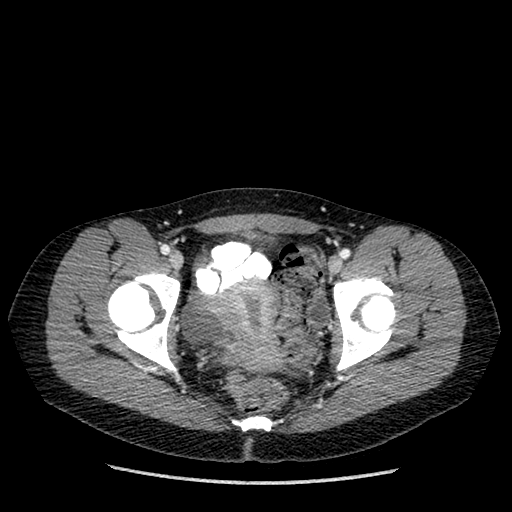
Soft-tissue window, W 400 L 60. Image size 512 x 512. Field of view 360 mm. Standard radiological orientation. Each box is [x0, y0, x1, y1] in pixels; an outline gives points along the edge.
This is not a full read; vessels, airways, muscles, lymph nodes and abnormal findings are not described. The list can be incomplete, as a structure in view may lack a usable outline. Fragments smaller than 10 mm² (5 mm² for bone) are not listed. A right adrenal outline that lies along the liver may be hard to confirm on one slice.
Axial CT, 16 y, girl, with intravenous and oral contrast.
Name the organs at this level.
Small intestine, large intestine, urinary bladder, rectum, uterus and cervix, gonads (ovaries), right femoral head and left femoral head.
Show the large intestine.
Outline 288,242 312,248 319,256 323,267 323,277 308,297 304,307 304,315 309,321 318,345 315,358 304,367 291,364 284,353 284,340 278,330 283,299 271,282 272,273 278,266 278,254.
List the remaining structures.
Small intestine: outline 230,241 241,242 264,254 270,264 269,275 267,277 248,277 228,285 214,296 210,296 196,286 195,273 210,260 210,253 215,247
Urinary bladder: [240, 232, 277, 246]
Rectum: [226, 370, 289, 415]
Uterus and cervix: outline 246,280 266,282 279,297 279,308 273,325 281,345 282,361 272,371 254,371 242,363 234,333 220,308 221,294
Gonads (ovaries): [181, 301, 225, 345]; [308, 298, 328, 327]
Right femoral head: [108, 283, 153, 331]
Left femoral head: [362, 296, 394, 330]
Other bones: outline 151,272 164,273 176,279 180,285 177,301 171,314 172,317 168,323 166,338 169,359 177,374 127,347 115,331 122,329 127,332 136,332 145,327 149,329 163,320 166,311 161,306 157,294 149,285 144,283 138,285 134,281 136,276; [232, 416, 274, 431]; outline 356,277 379,278 393,294 388,296 385,293 377,292 371,297 361,297 351,312 350,319 356,321 361,328 366,327 372,331 380,331 387,327 394,329 389,339 376,352 377,354 374,353 339,370 337,365 341,356 343,336 335,307 333,288 338,282 345,282
Skin surface: outline 227,188 279,188 311,194 349,208 414,224 456,246 483,280 499,324 491,354 466,399 450,411 377,447 334,459 298,463 217,463 165,455 106,435 52,406 32,379 10,325 10,308 15,295 41,250 59,234 91,220